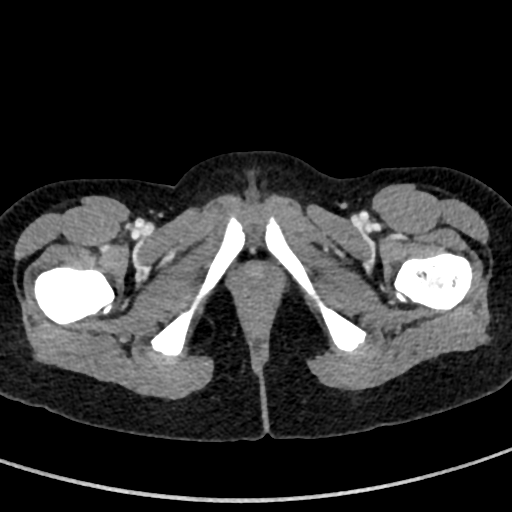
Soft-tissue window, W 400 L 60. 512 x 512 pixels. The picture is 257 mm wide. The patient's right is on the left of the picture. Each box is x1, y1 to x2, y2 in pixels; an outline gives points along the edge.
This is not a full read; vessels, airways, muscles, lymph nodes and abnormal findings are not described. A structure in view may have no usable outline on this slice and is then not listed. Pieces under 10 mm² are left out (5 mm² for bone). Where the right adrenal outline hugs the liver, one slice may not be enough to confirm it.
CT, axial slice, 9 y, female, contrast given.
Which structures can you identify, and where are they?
[{"structure": "right proximal femur", "location": ["outline [53, 268, 100, 272, 114, 293, 110, 310, 107, 313, 93, 313, 61, 324, 52, 320, 40, 307, 34, 288, 39, 275]"]},
{"structure": "left proximal femur", "location": ["outline [444, 253, 462, 257, 469, 263, 471, 278, 463, 298, 456, 305, 445, 310, 413, 301, 407, 303, 400, 301, 395, 294, 394, 282, 403, 263, 408, 259, 426, 259]"]},
{"structure": "other bones", "location": ["outline [233, 217, 241, 225, 241, 230, 244, 234, 244, 243, 241, 249, 215, 284, 197, 302, 185, 333, 181, 351, 177, 355, 167, 356, 155, 350, 152, 347, 151, 341, 175, 319, 187, 312, 195, 302, 210, 266, 220, 249, 230, 219]", "outline [270, 218, 274, 219, 288, 247, 303, 266, 317, 298, 311, 295, 269, 250, 266, 243, 265, 235, 266, 226, 269, 223]", "outline [318, 301, 321, 302, 325, 307, 334, 311, 362, 330, 365, 333, 364, 340, 350, 352, 340, 349, 335, 344, 330, 334, 320, 309, 320, 306, 318, 304]"]},
{"structure": "outer skin contour", "location": ["outline [252, 150, 290, 154, 335, 176, 356, 176, 390, 167, 446, 167, 480, 180, 509, 199, 510, 386, 438, 415, 358, 435, 322, 440, 260, 439, 215, 445, 167, 443, 121, 435, 1, 398, 1, 210, 29, 192, 54, 182, 87, 178, 170, 182, 207, 158]"]}]